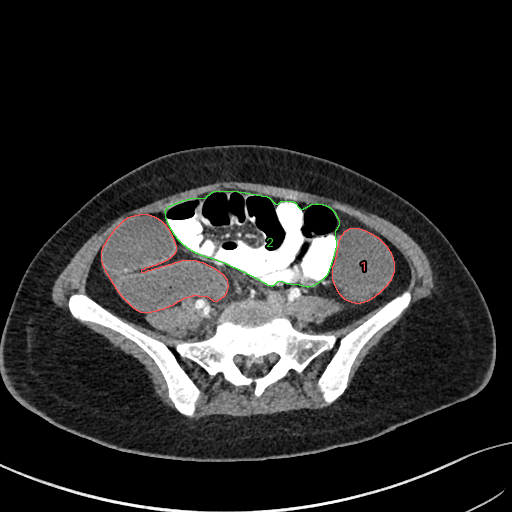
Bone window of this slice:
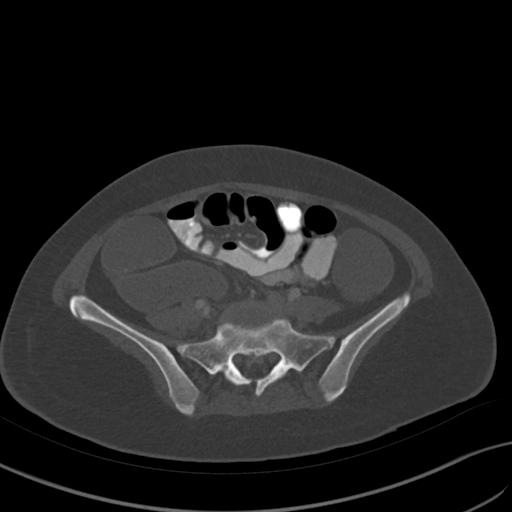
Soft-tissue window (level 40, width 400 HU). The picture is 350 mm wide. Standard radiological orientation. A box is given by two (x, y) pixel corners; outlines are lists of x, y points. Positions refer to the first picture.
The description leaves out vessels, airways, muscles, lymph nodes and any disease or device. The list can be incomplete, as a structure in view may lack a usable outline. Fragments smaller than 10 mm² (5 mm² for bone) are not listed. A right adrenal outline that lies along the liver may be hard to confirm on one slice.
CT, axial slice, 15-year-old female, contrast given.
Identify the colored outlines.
1: large intestine
2: small intestine
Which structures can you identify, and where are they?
Small intestine at outline (213, 191) (267, 196) (276, 204) (293, 201) (301, 209) (316, 203) (330, 207) (339, 225) (327, 275) (308, 287) (282, 281) (271, 286) (187, 248) (173, 234) (164, 211) (172, 204) (189, 198) (204, 198). Large intestine: outline (139, 214) (161, 220) (176, 245) (176, 251) (170, 258) (146, 267) (142, 272) (181, 260) (196, 260) (225, 276) (228, 284) (225, 295) (217, 301) (193, 295) (151, 312) (133, 308) (106, 273) (101, 250) (124, 219); outline (349, 228) (359, 228) (378, 237) (391, 252) (394, 261) (394, 272) (388, 284) (374, 297) (360, 303) (344, 299) (338, 293) (332, 280) (332, 266) (338, 242) (343, 232). The skeleton is at outline (74, 295) (85, 296) (125, 324) (161, 342) (168, 349) (198, 391) (191, 414) (183, 413) (176, 407) (169, 395) (168, 385) (158, 365) (137, 343) (110, 327) (83, 320) (71, 312) (69, 301); outline (276, 318) (287, 320) (293, 329) (302, 334) (333, 336) (335, 339) (331, 347) (313, 357) (301, 371) (290, 368) (283, 376) (267, 385) (258, 396) (255, 393) (256, 380) (271, 371) (280, 359) (278, 353) (273, 351) (257, 357) (252, 353) (235, 354) (232, 358) (235, 366) (243, 376) (251, 380) (248, 384) (236, 385) (222, 371) (210, 374) (177, 349) (180, 344) (209, 340) (225, 322) (255, 328); outline (406, 293) (409, 294) (410, 298) (407, 305) (394, 318) (376, 331) (361, 347) (349, 369) (344, 390) (331, 401) (327, 401) (319, 381) (338, 351) (341, 341) (390, 302). The outer skin contour is at outline (235, 144) (273, 146) (334, 162) (392, 191) (429, 219) (470, 273) (491, 317) (495, 361) (482, 389) (467, 399) (360, 443) (308, 455) (260, 461) (181, 461) (127, 453) (66, 431) (16, 400) (1, 382) (1, 328) (26, 270) (43, 245) (96, 194) (143, 164) (182, 150).